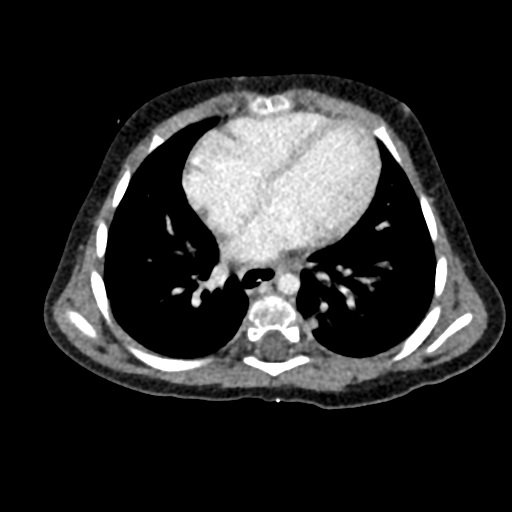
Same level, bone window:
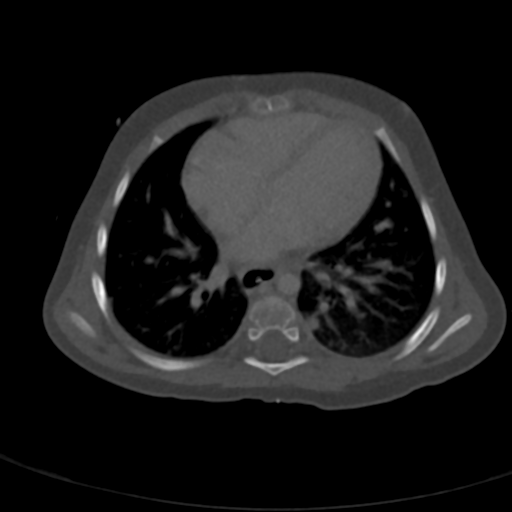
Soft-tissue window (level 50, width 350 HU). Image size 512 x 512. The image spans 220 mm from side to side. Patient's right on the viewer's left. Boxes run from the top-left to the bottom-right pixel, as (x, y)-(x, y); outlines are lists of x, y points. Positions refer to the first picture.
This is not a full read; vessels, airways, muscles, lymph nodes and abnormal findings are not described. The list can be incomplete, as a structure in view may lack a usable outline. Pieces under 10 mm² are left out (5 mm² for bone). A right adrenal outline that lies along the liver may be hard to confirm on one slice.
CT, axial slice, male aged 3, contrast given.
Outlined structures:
Vertebral canal: outline (271, 330) (279, 332) (286, 339) (289, 346) (288, 355) (283, 359) (276, 361) (266, 359) (260, 352) (260, 340) (266, 332). Right lung: outline (207, 120) (212, 123) (189, 149) (179, 183) (187, 205) (215, 242) (217, 259) (206, 277) (198, 273) (189, 276) (193, 284) (189, 305) (196, 310) (202, 304) (205, 292) (211, 295) (217, 290) (222, 291) (226, 282) (233, 278) (246, 298) (247, 306) (235, 332) (222, 345) (202, 355) (175, 356) (140, 342) (114, 315) (105, 281) (108, 237) (118, 207) (145, 160) (175, 134) with a hole (166, 213) (177, 232) (175, 237) (164, 229) with a hole (186, 238) (198, 249) (194, 259) (171, 252) (172, 249) (182, 249) with a hole (175, 285) (187, 288) (180, 295) (171, 297) (168, 293); area 33.7 cm². Left lung at outline (378, 142) (385, 145) (401, 166) (419, 200) (435, 249) (434, 293) (425, 316) (401, 343) (373, 357) (350, 358) (327, 350) (315, 340) (296, 309) (295, 297) (307, 256) (345, 232) (368, 204) (380, 167); area 33.4 cm². The heart is at outline (287, 112) (315, 113) (362, 124) (371, 135) (377, 151) (377, 181) (361, 214) (333, 239) (317, 247) (284, 251) (266, 262) (246, 261) (228, 250) (191, 204) (183, 186) (184, 167) (195, 145) (214, 126) (236, 118); area 41.8 cm². Esophagus at outline (258, 265) (271, 265) (275, 267) (277, 269) (277, 276) (270, 282) (262, 283) (254, 290) (246, 290) (242, 285) (240, 276) (242, 272) (246, 269); area 1.3 cm². Bone at (69, 312)-(95, 336); (91, 272)-(107, 317); (96, 223)-(106, 256); (113, 172)-(129, 205); outline (133, 349) (158, 358) (200, 363) (194, 367) (182, 370) (163, 370) (145, 362) (132, 351); outline (300, 356) (306, 357) (308, 360) (304, 363) (286, 369) (275, 375) (272, 375) (244, 361) (245, 358) (252, 357) (260, 362) (282, 363); outline (268, 297) (276, 297) (281, 299) (293, 310) (295, 317) (289, 323) (289, 326) (297, 328) (297, 341) (291, 341) (277, 328) (267, 329) (256, 340) (251, 340) (248, 337) (248, 330) (251, 327) (247, 317) (248, 314) (257, 302) (262, 302); outline (283, 94) (288, 97) (290, 102) (287, 108) (282, 111) (260, 113) (256, 111) (253, 106) (252, 102) (258, 96) (270, 97); outline (381, 127) (384, 128) (395, 148) (399, 160) (394, 156) (384, 141) (374, 132) (375, 130); outline (435, 308) (439, 309) (439, 314) (436, 322) (429, 333) (411, 352) (407, 355) (396, 359) (395, 358) (403, 350) (406, 341) (419, 327) (428, 314); (421, 198)-(436, 239); outline (467, 313) (471, 315) (471, 319) (465, 325) (450, 334) (432, 351) (427, 350) (458, 318); (435, 258)-(446, 295). The body surface (skin) is at outline (294, 72) (332, 74) (364, 82) (392, 95) (415, 115) (431, 144) (475, 250) (506, 307) (505, 327) (493, 348) (472, 367) (451, 378) (387, 401) (349, 408) (256, 399) (204, 400) (152, 395) (104, 379) (70, 358) (47, 329) (44, 318) (46, 295) (77, 212) (122, 125) (152, 98) (189, 82) (220, 76).